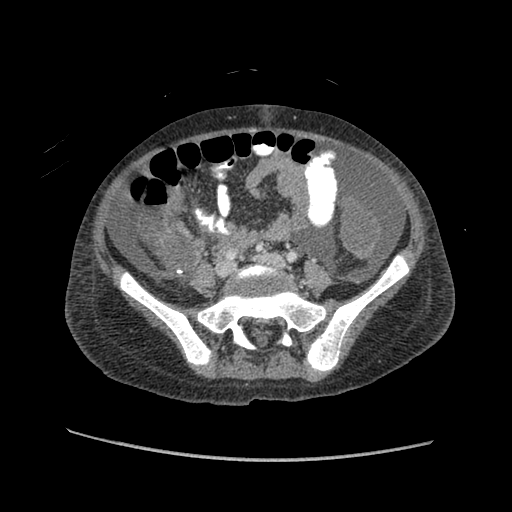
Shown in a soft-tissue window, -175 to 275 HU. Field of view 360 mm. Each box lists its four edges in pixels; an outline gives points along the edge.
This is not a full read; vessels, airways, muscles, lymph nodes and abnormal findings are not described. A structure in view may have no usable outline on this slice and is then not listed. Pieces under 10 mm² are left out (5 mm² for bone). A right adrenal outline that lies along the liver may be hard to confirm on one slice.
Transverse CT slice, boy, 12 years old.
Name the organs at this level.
Small intestine and large intestine.
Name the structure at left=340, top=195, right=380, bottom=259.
Large intestine.
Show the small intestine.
Outline (250, 131) (301, 134) (317, 140) (323, 150) (333, 152) (337, 197) (331, 219) (324, 225) (305, 229) (284, 240) (258, 241) (243, 251) (235, 251) (216, 261) (212, 255) (212, 239) (199, 230) (194, 220) (194, 205) (199, 204) (218, 214) (218, 196) (224, 196) (228, 210) (226, 220) (258, 231) (280, 212) (289, 214) (291, 201) (278, 192) (275, 173) (262, 180) (258, 197) (246, 188) (245, 178) (258, 161) (255, 154) (240, 159) (229, 170) (222, 192) (220, 184) (204, 164) (199, 171) (188, 173) (183, 181) (182, 219) (187, 230) (205, 243) (205, 250) (192, 272) (184, 276) (173, 275) (154, 253) (142, 232) (127, 193) (131, 176) (153, 154) (165, 148) (206, 137).
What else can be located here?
- Bones: outline (126, 273) (153, 298) (185, 316) (193, 331) (209, 351) (209, 357) (206, 362) (193, 363) (189, 361) (180, 341) (169, 326) (148, 307) (132, 297) (121, 287) (120, 280); outline (283, 292) (293, 293) (312, 304) (323, 307) (325, 316) (305, 331) (289, 327) (281, 316) (267, 318) (242, 316) (238, 319) (237, 324) (251, 344) (252, 348) (250, 349) (234, 340) (230, 328) (221, 332) (213, 331) (198, 319) (200, 312) (229, 296) (261, 298); left=240, top=266, right=264, bottom=276; left=282, top=335, right=291, bottom=345; outline (397, 256) (403, 258) (408, 271) (366, 304) (352, 320) (342, 337) (338, 340) (339, 344) (336, 343) (335, 348) (338, 354) (335, 364) (325, 370) (314, 368) (308, 360) (308, 353) (313, 343) (325, 331) (336, 310) (367, 292) (380, 279)
- Skin surface: outline (248, 104) (288, 106) (335, 116) (376, 139) (408, 168) (431, 206) (451, 273) (455, 303) (449, 325) (433, 345) (406, 364) (369, 384) (334, 395) (295, 401) (260, 399) (242, 405) (218, 405) (181, 401) (112, 379) (79, 348) (64, 311) (74, 244) (88, 205) (118, 162) (156, 131) (196, 112)